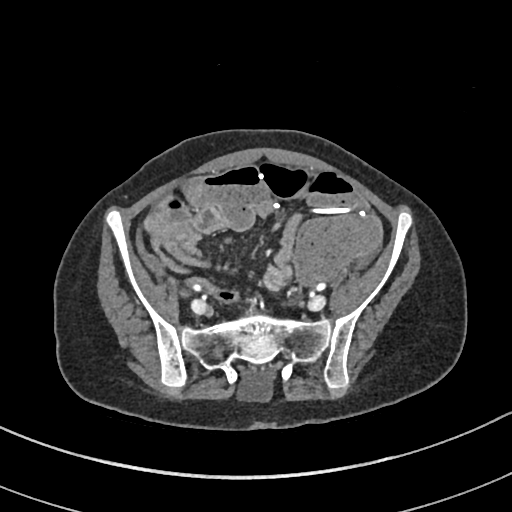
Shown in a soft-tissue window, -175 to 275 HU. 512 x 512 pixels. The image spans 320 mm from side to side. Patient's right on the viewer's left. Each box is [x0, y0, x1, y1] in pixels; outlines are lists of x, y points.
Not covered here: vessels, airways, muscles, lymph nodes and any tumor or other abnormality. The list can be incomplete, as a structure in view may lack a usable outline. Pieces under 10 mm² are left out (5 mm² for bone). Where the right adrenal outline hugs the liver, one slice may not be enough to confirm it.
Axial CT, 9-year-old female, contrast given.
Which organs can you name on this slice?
Small bowel and large bowel.
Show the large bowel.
Outline 263,161 307,168 312,172 332,170 355,187 376,214 382,228 381,247 373,261 367,267 343,268 334,281 303,285 295,273 293,254 297,234 308,218 308,205 305,196 297,196 287,199 270,197 251,203 254,221 243,230 232,228 217,207 193,208 189,227 171,240 155,239 162,251 187,271 179,272 167,267 153,249 150,241 153,236 145,227 150,205 188,176 211,175; outline 190,277 202,277 217,288 235,291 239,294 239,298 233,303 220,302 201,284 194,283 186,285 183,281.
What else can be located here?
- Small bowel: outline 208,207 216,208 227,225 226,228 217,229 204,236 196,244 196,247 211,262 211,266 203,267 182,263 172,256 163,247 161,242 170,243 179,234 188,230 192,226 193,214; [223, 262, 241, 273]; [252, 200, 274, 218]; outline 296,213 299,213 300,218 292,241 291,280 283,290 270,291 264,284 264,276 271,261 278,251 280,239 286,224
- Bone: outline 112,211 119,213 130,267 137,286 153,310 176,331 180,349 184,357 186,376 184,383 180,386 167,385 162,381 162,366 154,334 154,322 134,289 118,242 107,221 108,214; outline 252,316 311,325 326,320 330,330 327,345 318,357 311,360 295,360 286,350 278,351 262,363 234,357 229,365 237,376 230,383 221,367 209,369 192,350 182,344 182,332 186,328 200,331; [282, 364, 291, 379]; outline 403,212 409,215 411,222 405,232 397,259 381,287 359,313 351,332 346,358 347,383 345,385 341,384 338,387 330,387 326,381 325,370 330,354 331,338 335,322 337,319 357,309 384,277 392,256 398,219
- Body surface (skin): outline 249,128 295,130 329,140 411,192 434,213 453,243 465,275 467,327 459,357 435,384 408,399 356,417 291,429 247,433 184,429 144,421 86,402 73,391 60,371 54,332 54,282 74,232 105,195 165,150 201,134